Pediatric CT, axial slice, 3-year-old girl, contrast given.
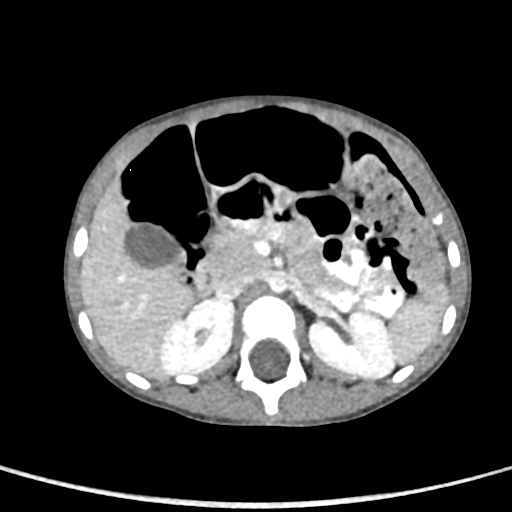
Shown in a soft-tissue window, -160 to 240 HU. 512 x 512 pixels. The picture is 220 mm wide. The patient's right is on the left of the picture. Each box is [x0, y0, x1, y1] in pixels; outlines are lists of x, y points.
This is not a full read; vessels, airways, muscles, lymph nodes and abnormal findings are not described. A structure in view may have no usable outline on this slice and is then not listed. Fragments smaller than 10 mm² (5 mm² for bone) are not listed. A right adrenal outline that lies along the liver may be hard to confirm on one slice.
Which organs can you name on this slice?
Vertebral canal, liver, gallbladder, spleen, stomach, pancreas, duodenum, small bowel, large bowel, right kidney and left kidney.
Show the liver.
Outline 116,175 127,219 118,239 123,257 131,265 146,271 175,268 189,299 188,308 165,326 159,340 157,355 161,368 171,378 168,382 153,380 113,360 100,344 84,306 82,258 89,244 95,208.
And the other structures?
Vertebral canal: [251, 339, 288, 378]
Gallbladder: [121, 223, 180, 269]
Spleen: outline 420,299 444,300 446,304 443,318 431,345 426,351 413,361 400,365 395,360 393,353 389,334 390,322 406,303
Stomach: outline 274,103 315,113 345,133 347,159 341,183 328,191 291,194 253,175 227,189 209,189 198,165 192,123 210,114
Pancreas: [219, 237, 271, 276]
Duodenum: [195, 256, 221, 296]
Small bowel: outline 253,177 292,196 341,191 387,247 389,267 404,299 387,321 362,309 342,313 313,295 298,283 280,252 264,239 242,235 221,246 217,244 210,193 231,189
Large bowel: outline 180,122 189,124 197,169 208,195 213,219 211,249 193,273 194,287 202,300 193,305 176,267 182,257 179,241 161,225 130,222 120,186 120,172 125,163 164,128; outline 346,130 365,132 377,138 415,188 445,255 447,299 405,298 392,270 388,245 341,188 349,162
Right kidney: outline 212,299 226,299 233,304 232,337 228,350 214,365 200,373 181,375 168,373 160,356 160,347 167,328 178,319 185,320 197,305
Left kidney: outline 356,311 377,316 387,330 394,368 380,379 365,379 340,371 317,357 310,345 309,329 312,323 317,321 326,322 348,345 353,339 348,321 350,315
Bone: [74, 230, 87, 253]; [79, 315, 91, 335]; [129, 374, 147, 387]; [179, 376, 194, 383]; outline 265,296 278,298 290,308 294,318 293,334 298,347 298,359 304,373 304,378 298,384 279,397 277,408 272,413 266,410 261,398 253,391 246,389 238,378 242,363 241,351 246,337 243,324 244,313 254,301 with a hole 267,337 278,339 290,352 290,363 286,374 280,380 269,384 260,381 253,374 247,360 251,347 260,339; [395, 367, 410, 380]; [443, 309, 455, 331]; [448, 245, 459, 264]
Body surface (skin): outline 235,96 315,98 370,116 402,134 421,153 457,213 471,264 471,297 465,323 443,362 422,383 384,407 348,421 317,427 206,423 155,407 119,389 96,368 74,332 64,295 64,250 76,201 92,169 108,149 133,128 193,104